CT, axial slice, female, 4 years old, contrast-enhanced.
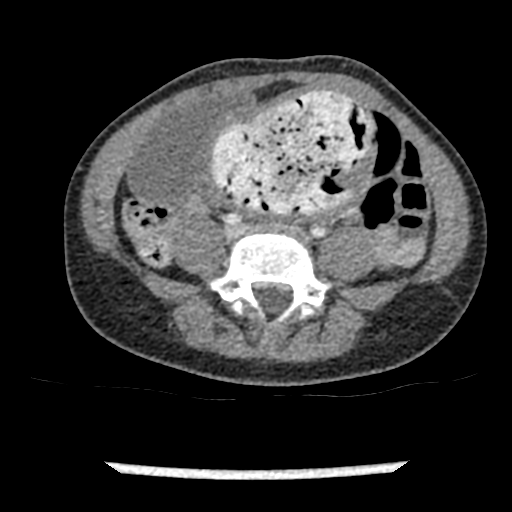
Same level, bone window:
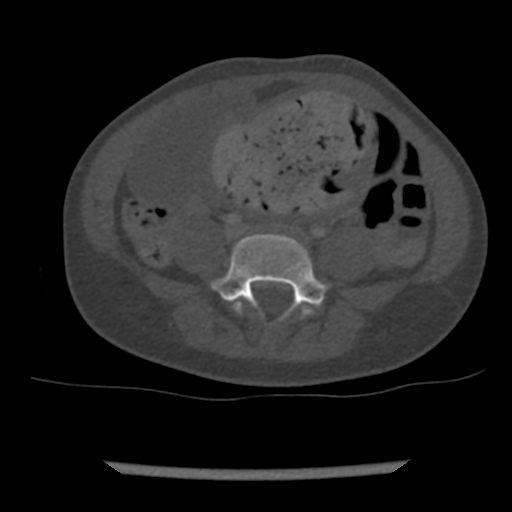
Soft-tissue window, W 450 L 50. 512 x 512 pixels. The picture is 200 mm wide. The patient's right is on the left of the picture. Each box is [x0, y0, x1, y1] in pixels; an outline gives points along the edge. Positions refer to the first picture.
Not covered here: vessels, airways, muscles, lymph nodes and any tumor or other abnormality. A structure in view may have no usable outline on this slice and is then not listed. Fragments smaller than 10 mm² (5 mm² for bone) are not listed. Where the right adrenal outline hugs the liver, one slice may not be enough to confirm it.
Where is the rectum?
Outline 271,101 279,103 285,110 287,138 298,157 320,164 354,164 364,170 365,186 352,203 308,219 275,220 240,213 211,194 203,177 210,140 223,124 239,113.
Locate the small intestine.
At [178, 187, 212, 215]; outline 407,138 419,150 427,183 429,217 426,249 423,258 411,267 380,269 374,244 358,218 358,203 370,182 388,178 396,171 402,161.
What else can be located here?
Large intestine: outline 127,198 137,198 152,204 166,204 177,211 179,224 174,235 172,258 167,266 155,268 148,265 125,233 121,221 121,205; outline 316,86 350,94 385,112 395,121 403,135 403,148 391,173 371,179 359,163 312,161 295,151 290,140 288,113 277,97 285,92
Urinary bladder: outline 233,89 248,90 255,99 211,134 195,186 185,195 163,202 150,201 136,194 128,180 128,166 134,146 144,130 171,108
Bones: outline 254,234 285,235 293,238 307,251 314,277 328,285 320,305 302,303 313,311 311,313 301,316 300,304 279,319 294,299 293,289 289,284 252,282 251,290 257,307 239,297 240,313 233,308 235,299 225,300 212,288 211,283 227,273 236,243 247,235
Skin surface: outline 313,55 350,58 378,72 445,136 469,168 483,203 486,250 479,282 461,317 433,347 399,367 304,387 243,385 209,379 140,357 107,340 87,322 76,305 64,258 66,194 74,170 89,145 133,104 194,68 231,58